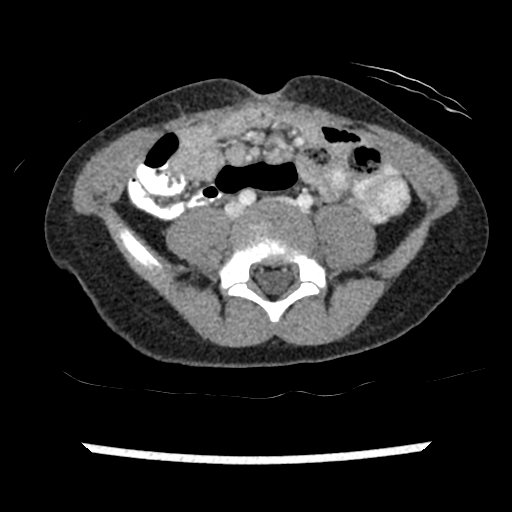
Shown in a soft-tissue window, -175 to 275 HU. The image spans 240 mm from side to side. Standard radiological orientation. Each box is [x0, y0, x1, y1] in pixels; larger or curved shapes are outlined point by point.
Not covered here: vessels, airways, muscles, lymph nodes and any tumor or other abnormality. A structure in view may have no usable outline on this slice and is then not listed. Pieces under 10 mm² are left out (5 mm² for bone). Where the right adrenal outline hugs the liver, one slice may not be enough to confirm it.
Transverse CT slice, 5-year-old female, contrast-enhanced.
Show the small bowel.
Outline 256,106 278,108 344,127 367,140 352,145 343,157 345,167 338,167 328,147 306,142 295,129 286,128 283,139 268,148 264,146 267,128 249,129 242,134 248,145 246,160 224,162 213,176 212,184 223,196 217,202 191,207 171,221 160,219 130,203 129,178 156,138 169,130; outline 298,162 314,171 345,176 357,182 381,173 386,163 389,163 405,179 410,193 410,204 393,220 382,225 374,225 351,205 321,199 303,182.
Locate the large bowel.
Outline 307,143 327,148 333,166 338,169 346,168 345,156 352,147 359,144 376,146 383,155 383,169 359,180 342,173 313,169 298,161 296,165 299,182 284,192 263,192 246,188 234,195 225,195 213,183 223,164 257,160 286,161.
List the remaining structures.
- Bone: outline 124,231 127,231 145,248 155,259 155,264 145,265 132,255 124,244 121,237 121,234; outline 264,240 277,242 284,248 284,251 268,255 249,267 246,285 263,300 269,302 283,300 299,287 301,283 300,269 291,258 295,253 314,261 322,269 325,280 316,293 292,302 275,321 258,303 245,297 230,294 222,285 220,275 222,269 237,251
- Body surface (skin): outline 301,76 334,78 363,91 431,137 459,162 474,184 487,218 487,243 478,267 415,327 388,343 352,355 274,367 217,368 165,363 139,353 103,323 79,286 50,254 45,237 46,210 62,168 73,153 96,133 142,103 169,90 207,79 228,79 268,91